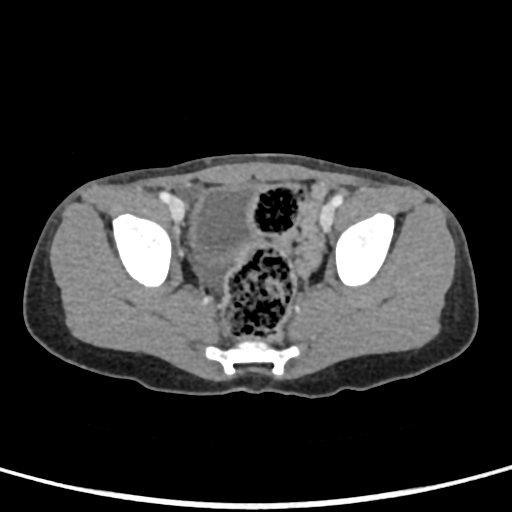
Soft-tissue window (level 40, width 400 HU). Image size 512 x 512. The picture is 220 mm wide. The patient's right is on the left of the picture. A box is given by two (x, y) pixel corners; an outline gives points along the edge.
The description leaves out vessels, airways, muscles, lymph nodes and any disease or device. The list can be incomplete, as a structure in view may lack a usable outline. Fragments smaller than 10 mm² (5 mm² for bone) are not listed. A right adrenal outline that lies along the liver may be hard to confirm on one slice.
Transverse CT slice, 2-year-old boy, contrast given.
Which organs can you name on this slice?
Urinary bladder, rectum and large intestine.
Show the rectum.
Outline (261, 242) (275, 244) (287, 255) (296, 276) (296, 293) (281, 339) (268, 342) (239, 341) (232, 338) (222, 324) (220, 309) (224, 283) (228, 267) (246, 249).
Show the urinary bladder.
Outline (228, 183) (256, 185) (249, 199) (247, 215) (258, 237) (242, 250) (233, 262) (223, 266) (203, 265) (194, 259) (190, 244) (189, 220) (192, 208) (201, 193).
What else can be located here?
- Large intestine: outline (278, 182) (301, 183) (306, 187) (308, 193) (306, 211) (297, 222) (295, 231) (290, 239) (261, 236) (250, 220) (250, 203) (258, 188) (263, 184)
- Bones: outline (124, 214) (157, 224) (169, 239) (171, 252) (168, 270) (164, 280) (157, 286) (146, 286) (139, 282) (128, 272) (122, 262) (114, 237) (113, 221); outline (246, 342) (256, 344) (261, 343) (267, 349) (277, 352) (296, 347) (298, 353) (297, 355) (292, 356) (285, 361) (283, 365) (283, 371) (280, 374) (273, 372) (274, 364) (271, 361) (234, 362) (232, 364) (234, 371) (233, 373) (228, 374) (224, 370) (223, 365) (218, 360) (211, 359) (206, 355) (206, 349) (209, 347) (216, 348) (221, 352) (227, 352) (232, 349) (238, 349) (241, 344); outline (377, 213) (387, 214) (393, 219) (392, 235) (385, 257) (375, 274) (365, 283) (347, 285) (340, 278) (337, 270) (336, 245) (338, 240) (348, 228)
- Skin surface: outline (260, 152) (298, 154) (374, 169) (405, 178) (436, 196) (450, 210) (463, 231) (475, 277) (478, 321) (466, 348) (449, 361) (423, 373) (368, 389) (322, 397) (277, 393) (190, 395) (159, 391) (83, 369) (57, 357) (34, 338) (23, 312) (26, 275) (48, 218) (69, 194) (90, 181) (120, 172) (209, 156)